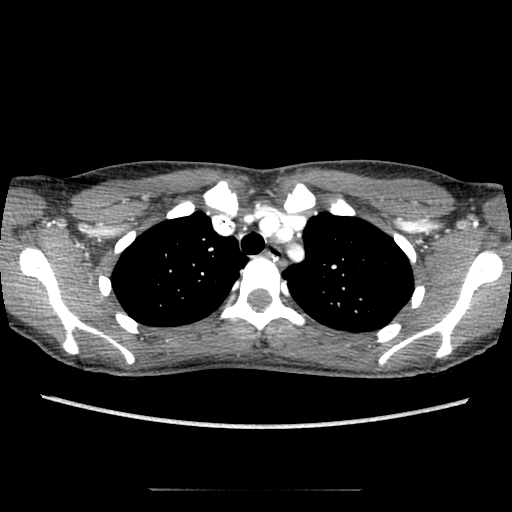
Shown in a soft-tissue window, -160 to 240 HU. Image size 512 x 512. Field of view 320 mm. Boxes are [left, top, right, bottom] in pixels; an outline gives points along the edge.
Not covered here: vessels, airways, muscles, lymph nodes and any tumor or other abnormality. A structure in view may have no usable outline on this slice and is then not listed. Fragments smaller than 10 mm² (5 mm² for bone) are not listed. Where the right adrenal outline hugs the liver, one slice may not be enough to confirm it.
Axial CT, 15-year-old female, with intravenous and oral contrast.
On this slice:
- Spinal canal: outline 256,288 263,288 267,290 271,296 271,303 262,312 255,311 247,302 247,295
- Right lung: outline 196,210 202,210 210,217 219,234 238,235 238,251 248,261 223,305 211,316 178,328 144,326 123,311 114,299 110,280 112,266 120,253 149,225 164,218 187,216
- Left lung: outline 323,213 356,218 371,225 389,237 407,259 413,289 409,298 383,325 363,330 333,327 310,315 292,295 283,272 306,259 304,230 312,217
- Esophagus: outline 269,241 275,241 282,249 284,254 284,259 282,263 278,264 265,255 265,250
- Skeleton: outline 28,248 38,250 47,260 57,282 61,299 68,310 83,324 94,330 103,332 126,349 133,357 131,362 128,362 123,353 107,340 105,341 103,338 96,336 93,332 79,327 74,327 71,331 77,351 71,353 65,349 64,342 67,330 52,307 45,286 37,278 25,274 20,268 20,255; [99, 276, 110, 295]; [115, 232, 135, 252]; outline 118,314 123,314 135,322 136,331 134,333 128,331 121,326 116,318; outline 184,202 190,202 193,205 193,210 189,214 177,217 168,216 168,213 171,210; outline 219,182 224,182 227,185 228,189 235,195 237,199 237,210 233,215 211,207 207,204 204,198 204,195; outline 256,257 265,258 276,267 279,279 287,290 285,293 281,292 279,294 280,301 303,319 301,323 294,323 285,317 277,317 270,320 263,327 258,328 243,318 224,317 222,315 226,308 237,301 243,271 with a hole 259,287 267,290 272,299 271,303 262,312 254,311 246,301 248,294; outline 298,184 302,184 313,195 315,200 314,203 311,207 307,209 288,212 284,207 285,202 289,194; outline 339,200 345,202 353,210 353,213 351,215 340,215 333,213 331,211 332,205; outline 391,324 397,324 399,326 398,332 387,341 380,341 378,339 378,333 383,328; outline 484,252 495,254 500,259 501,273 493,281 478,286 473,292 469,306 451,331 449,337 450,351 442,356 437,354 442,344 442,335 438,331 434,331 413,339 381,363 380,358 388,350 439,323 453,309 470,266; outline 396,234 403,237 412,246 415,252 414,260 412,260 395,241 394,236; [412, 286, 423, 307]
- Outer skin contour: outline 350,159 412,164 461,180 488,182 500,189 510,213 510,298 497,337 484,352 442,373 394,381 355,381 261,369 206,369 145,379 123,379 70,367 20,335 10,323 1,298 0,229 8,192 18,178 30,175 65,177 145,160 272,168